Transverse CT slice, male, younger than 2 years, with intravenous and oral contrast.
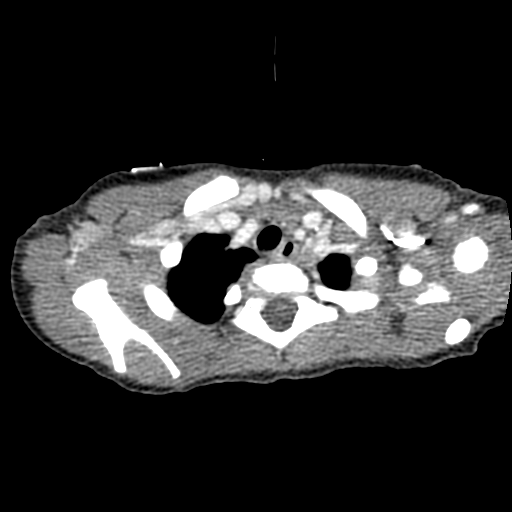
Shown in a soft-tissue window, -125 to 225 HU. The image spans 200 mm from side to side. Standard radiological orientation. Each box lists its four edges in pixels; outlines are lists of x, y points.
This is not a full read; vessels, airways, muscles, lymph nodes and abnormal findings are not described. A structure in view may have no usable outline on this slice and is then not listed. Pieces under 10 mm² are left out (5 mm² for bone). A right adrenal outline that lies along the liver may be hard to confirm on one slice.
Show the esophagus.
At left=277, top=238, right=297, bottom=260.
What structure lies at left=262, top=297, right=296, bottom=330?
Spinal canal.
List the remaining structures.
Right lung: outline (201, 234) (226, 238) (222, 248) (224, 255) (229, 250) (242, 248) (254, 255) (250, 261) (245, 261) (241, 265) (237, 276) (225, 287) (221, 298) (223, 309) (210, 321) (197, 319) (178, 306) (171, 297) (169, 288) (172, 271) (182, 261) (184, 252) (191, 242)
Left lung: left=319, top=254, right=350, bottom=288
Bones: outline (96, 279) (103, 279) (106, 282) (108, 294) (121, 311) (133, 324) (145, 331) (172, 361) (179, 371) (176, 377) (173, 377) (156, 353) (133, 338) (127, 340) (123, 346) (125, 371) (119, 372) (114, 368) (112, 357) (100, 339) (92, 319) (83, 310) (76, 307) (72, 300) (80, 286); left=144, top=284, right=175, bottom=319; left=160, top=241, right=181, bottom=267; outline (219, 176) (227, 176) (235, 180) (238, 186) (238, 193) (225, 201) (214, 204) (207, 211) (203, 210) (200, 213) (198, 219) (191, 218) (191, 215) (185, 215) (184, 205) (189, 195) (199, 187) (214, 180); left=224, top=285, right=240, bottom=304; outline (299, 295) (306, 296) (326, 307) (334, 308) (337, 317) (327, 322) (314, 324) (300, 332) (280, 348) (240, 328) (233, 321) (238, 311) (250, 298) (261, 298) (264, 300) (259, 310) (261, 318) (273, 331) (284, 332) (292, 325) (298, 310) (298, 304) (294, 298); left=253, top=263, right=307, bottom=293; outline (325, 189) (332, 190) (347, 196) (358, 206) (365, 218) (366, 229) (364, 236) (361, 236) (341, 218) (330, 211) (309, 191); outline (316, 286) (322, 286) (331, 290) (344, 292) (367, 291) (375, 294) (378, 300) (376, 304) (369, 309) (348, 312) (342, 306) (335, 302) (321, 299) (315, 291); left=355, top=257, right=377, bottom=276; left=399, top=265, right=421, bottom=285; left=415, top=284, right=449, bottom=304; left=445, top=318, right=470, bottom=343; left=453, top=237, right=487, bottom=272
Skin surface: outline (343, 161) (420, 166) (489, 194) (510, 207) (507, 212) (511, 229) (511, 282) (506, 304) (510, 304) (510, 308) (468, 353) (417, 369) (354, 369) (308, 379) (224, 383) (176, 393) (148, 394) (121, 387) (52, 350) (29, 329) (18, 311) (11, 287) (11, 264) (18, 240) (34, 222) (67, 204) (104, 176) (129, 168) (171, 163) (221, 162) (290, 168)